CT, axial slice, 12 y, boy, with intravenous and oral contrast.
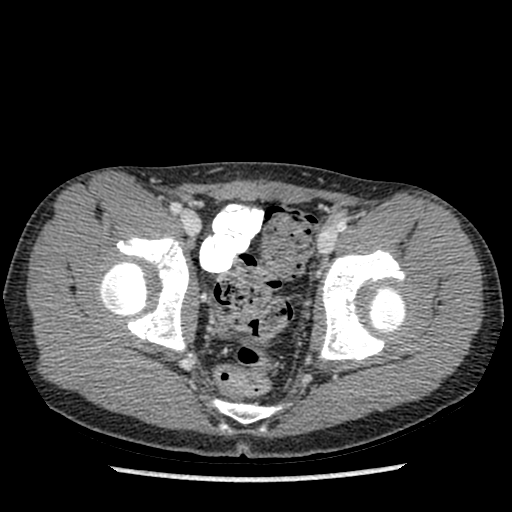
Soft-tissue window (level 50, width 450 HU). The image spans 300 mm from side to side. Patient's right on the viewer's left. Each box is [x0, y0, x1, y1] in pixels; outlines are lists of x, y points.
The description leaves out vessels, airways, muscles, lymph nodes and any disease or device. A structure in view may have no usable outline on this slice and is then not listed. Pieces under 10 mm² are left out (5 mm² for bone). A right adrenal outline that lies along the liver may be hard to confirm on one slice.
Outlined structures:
| Label | Position |
|---|---|
| Small intestine | outline 231,203 259,206 262,209 260,229 250,238 247,248 234,255 228,269 220,272 208,271 201,265 199,259 202,243 211,231 215,217 224,207 |
| Large intestine | outline 274,204 316,214 320,223 314,235 315,250 305,273 274,291 293,299 295,319 264,347 268,361 247,367 234,357 236,343 222,342 216,337 218,321 210,304 210,293 216,277 232,268 238,254 248,252 260,258 264,208 |
| Rectum | [212, 363, 272, 402] |
| Right femoral head | [100, 262, 146, 315] |
| Left femoral head | [368, 286, 405, 332] |
| Other bones | outline 136,237 147,240 169,237 176,241 182,250 188,271 188,282 180,308 181,336 184,343 181,350 147,338 142,339 132,333 127,326 128,322 156,309 163,287 156,263 136,255 128,255 120,251 116,245 119,241 126,244; outline 214,400 220,400 231,404 247,404 261,407 280,408 275,410 266,417 248,423 242,423 232,416 223,413 214,404; outline 377,250 387,252 398,264 404,277 401,280 391,276 375,281 367,279 356,290 352,301 358,321 371,336 383,341 383,347 377,353 360,360 321,357 327,329 323,287 332,264 344,256 367,255 |
| Outer skin contour | outline 204,162 281,162 323,168 358,178 417,186 455,208 487,245 497,269 503,303 495,344 471,391 428,419 382,439 343,451 294,459 214,459 159,451 90,431 53,409 37,388 22,359 1,293 12,256 29,218 54,189 92,170 |